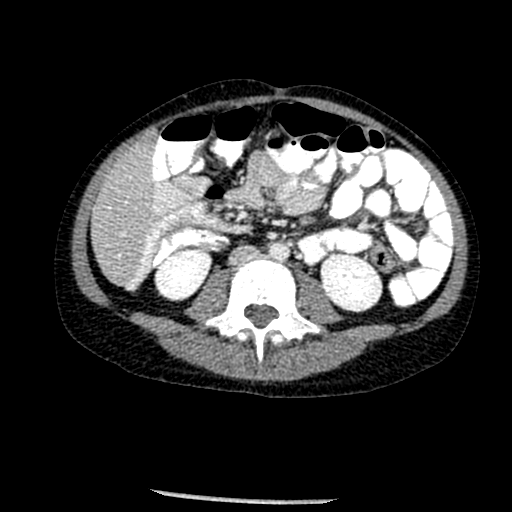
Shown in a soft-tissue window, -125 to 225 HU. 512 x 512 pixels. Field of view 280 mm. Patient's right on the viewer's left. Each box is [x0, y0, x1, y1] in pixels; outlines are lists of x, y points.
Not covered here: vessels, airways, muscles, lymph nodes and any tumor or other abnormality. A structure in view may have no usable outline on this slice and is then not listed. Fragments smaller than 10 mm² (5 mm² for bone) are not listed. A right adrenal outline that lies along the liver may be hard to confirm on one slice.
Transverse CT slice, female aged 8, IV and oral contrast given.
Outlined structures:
Liver: outline 148,130 155,133 152,222 143,243 137,271 129,281 121,283 107,275 96,253 92,235 93,211 113,166
Large intestine: outline 244,224 254,226 253,231 232,243 223,252 217,253 190,245 182,247 162,259 144,279 139,280 136,278 142,270 144,254 150,236 181,229 226,228; outline 236,104 253,106 259,124 247,149 229,172 183,170 156,179 157,139 169,120; [365, 242, 396, 274]
Right kidney: [155, 249, 211, 299]
Small intestine: outline 280,101 318,106 363,120 401,144 429,174 449,214 452,246 445,273 426,298 405,307 394,304 388,291 388,281 404,265 384,237 374,240 358,253 336,251 315,267 309,267 297,240 316,228 316,215 269,217 232,225 174,228 156,225 158,184 188,174 202,174 210,180 219,180 236,172 252,149 267,109
Left kidney: outline 334,254 356,256 366,261 376,271 382,287 379,298 372,306 359,311 349,310 335,304 328,297 321,281 321,267 323,262
Bones: outline 264,259 278,263 288,270 294,283 296,311 319,330 306,331 300,337 289,339 279,330 268,330 263,337 260,358 257,354 254,329 263,330 280,315 274,306 265,302 251,302 245,306 243,315 253,327 238,331 245,335 243,339 237,334 223,334 218,326 206,322 227,309 232,280 238,268 242,264
Skin surface: outline 230,79 257,80 282,87 320,85 342,90 404,124 445,163 463,191 473,216 479,245 479,279 465,331 443,360 403,381 373,391 332,397 274,398 140,377 98,357 69,334 56,301 54,253 62,213 79,177 107,142 142,115 189,90